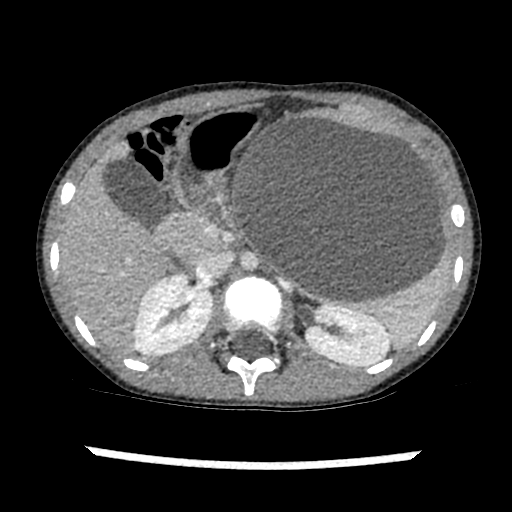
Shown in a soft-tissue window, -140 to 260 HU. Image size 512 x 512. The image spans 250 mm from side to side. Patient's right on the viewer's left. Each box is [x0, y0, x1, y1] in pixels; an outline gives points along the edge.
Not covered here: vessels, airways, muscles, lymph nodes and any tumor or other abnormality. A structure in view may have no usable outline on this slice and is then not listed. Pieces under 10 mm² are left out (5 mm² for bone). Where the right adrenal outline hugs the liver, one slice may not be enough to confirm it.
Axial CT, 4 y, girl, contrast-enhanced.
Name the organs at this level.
Liver, gallbladder, large intestine, right kidney, duodenum, pancreas, stomach, spleen, spinal canal and left kidney.
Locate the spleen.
Outline 341,103 373,110 413,135 429,153 443,189 452,246 447,287 430,321 401,349 393,347 388,328 378,317 352,307 307,297 273,270 246,242 232,211 232,182 236,166 247,145 266,125 297,110 336,107.
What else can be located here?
Liver: outline 118,140 125,141 127,151 102,164 100,187 123,215 149,234 165,269 139,294 133,315 132,354 129,357 107,347 78,314 66,292 61,265 64,225 77,185 92,163
Gallbladder: outline 117,158 125,158 134,164 164,193 167,200 167,212 163,221 156,228 150,230 141,226 118,207 104,191 101,182 102,167 107,162
Large intestine: outline 173,113 185,113 191,121 179,139 175,162 170,174 169,191 167,192 129,158 128,142 124,135 152,120
Right kidney: outline 172,273 184,274 191,287 207,288 211,292 211,318 203,333 189,345 166,355 143,355 133,344 133,329 140,299 154,281
Duodenum: outline 170,210 174,210 178,213 173,219 169,228 167,242 168,245 175,252 193,260 194,273 192,278 190,278 184,272 170,271 163,262 153,241 154,233 165,221
Pancreas: [169, 211, 219, 257]
Stomach: outline 233,107 255,107 261,112 261,121 237,149 230,166 206,197 200,202 192,201 184,195 179,180 183,135 203,114
Spinal canal: [232, 326, 269, 359]
Left kidney: outline 320,304 348,308 378,320 384,326 390,341 387,354 371,365 352,366 329,359 315,351 304,337 308,326 319,326 332,334 343,332 337,324 327,325 315,321 314,311
Bones: [50, 242, 59, 270]; [60, 182, 75, 204]; [75, 316, 95, 345]; [123, 359, 148, 371]; [224, 276, 281, 330]; outline 233,356 241,358 249,364 262,357 266,357 272,361 275,358 278,361 274,362 275,367 271,371 263,371 257,376 254,382 253,392 250,395 247,395 245,393 244,383 241,376 236,371 229,369 227,366 230,358; [367, 359, 392, 373]; [417, 321, 436, 345]; [451, 205, 464, 226]; [453, 256, 463, 282]
Skin surface: outline 230,81 276,84 348,81 383,88 407,100 433,120 449,138 465,168 481,230 481,254 473,295 461,321 442,347 411,375 376,395 327,409 277,410 211,409 143,399 122,389 96,369 65,336 46,304 36,262 38,223 48,190 72,151 101,122 141,100 187,85